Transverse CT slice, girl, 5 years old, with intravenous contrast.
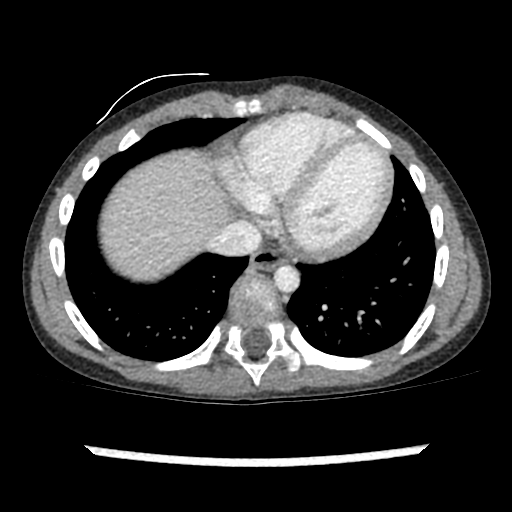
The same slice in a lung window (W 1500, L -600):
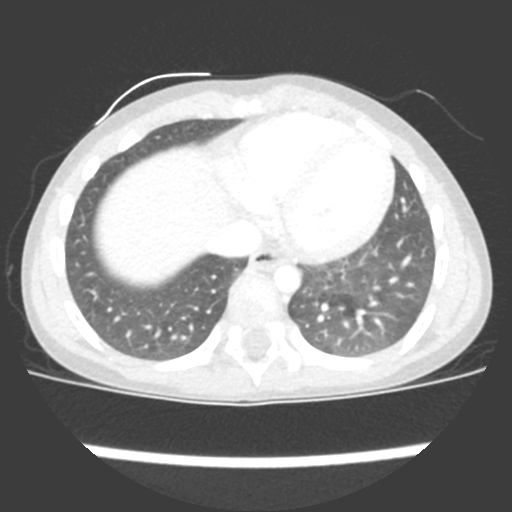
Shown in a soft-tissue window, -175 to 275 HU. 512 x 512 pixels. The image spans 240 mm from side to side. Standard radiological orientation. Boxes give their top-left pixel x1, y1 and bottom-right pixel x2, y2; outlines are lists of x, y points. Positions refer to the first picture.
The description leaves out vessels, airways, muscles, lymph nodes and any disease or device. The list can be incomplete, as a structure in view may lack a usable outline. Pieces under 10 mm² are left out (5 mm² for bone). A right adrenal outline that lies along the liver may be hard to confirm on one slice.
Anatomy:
Spinal canal: outline [251, 327, 261, 327, 265, 329, 270, 335, 270, 346, 262, 354, 249, 354, 242, 347, 241, 335, 246, 329]
Right lung: outline [182, 120, 229, 120, 234, 125, 205, 141, 172, 145, 126, 167, 107, 187, 95, 210, 95, 254, 109, 276, 141, 290, 165, 284, 207, 254, 244, 258, 247, 262, 242, 269, 233, 269, 234, 277, 227, 288, 225, 308, 208, 335, 186, 353, 166, 359, 150, 359, 113, 347, 88, 322, 68, 282, 66, 235, 82, 191, 105, 162, 137, 144, 153, 130]; 34.7 cm²
Left lung: outline [396, 161, 409, 175, 431, 227, 433, 271, 425, 300, 411, 326, 396, 341, 373, 348, 364, 340, 351, 348, 342, 346, 344, 339, 339, 335, 331, 343, 331, 351, 325, 351, 302, 334, 288, 312, 288, 305, 302, 285, 305, 270, 321, 270, 327, 280, 332, 278, 333, 271, 339, 272, 342, 282, 348, 280, 349, 256, 371, 240, 394, 199] with a hole [369, 293, 380, 303, 374, 308, 367, 305] with a hole [323, 301, 330, 306, 330, 318, 318, 324, 315, 318] with a hole [359, 307, 368, 311, 386, 311, 394, 317, 379, 317, 386, 330, 382, 341, 361, 333, 349, 339, 357, 327, 354, 318]; x1=363 y1=314 x2=379 y2=337; 26.7 cm²
Heart: outline [282, 111, 316, 112, 346, 122, 380, 145, 391, 160, 394, 183, 383, 217, 366, 240, 341, 256, 312, 263, 291, 258, 240, 212, 214, 168, 211, 149, 219, 138, 249, 120]; 44.4 cm²
Esophagus: outline [264, 248, 273, 248, 284, 255, 285, 260, 283, 264, 272, 272, 260, 271, 250, 266, 250, 259, 252, 255, 256, 251]; 1.5 cm²
Liver: outline [187, 149, 205, 151, 236, 216, 203, 248, 159, 279, 138, 281, 119, 274, 108, 263, 99, 240, 100, 214, 109, 193, 138, 165, 162, 154]; 27.7 cm²
Bones: outline [55, 237, 61, 240, 63, 245, 64, 265, 60, 275, 58, 275, 55, 272, 49, 256, 49, 243, 52, 238]; x1=59 y1=194 x2=73 y2=224; outline [66, 301, 71, 302, 77, 308, 87, 324, 95, 333, 101, 349, 93, 346, 73, 324, 64, 307, 64, 303]; x1=82 y1=157 x2=99 y2=180; x1=118 y1=129 x2=139 y2=150; outline [217, 326, 219, 327, 220, 332, 219, 340, 211, 351, 209, 359, 205, 363, 178, 370, 160, 370, 156, 367, 158, 364, 185, 356, 196, 350, 206, 341]; outline [271, 323, 280, 323, 283, 326, 283, 338, 286, 344, 299, 355, 300, 362, 298, 367, 291, 371, 290, 364, 292, 361, 286, 356, 277, 355, 268, 364, 260, 376, 259, 382, 256, 384, 244, 367, 225, 350, 229, 340, 229, 331, 233, 326, 236, 326, 240, 330, 240, 346, 244, 351, 241, 360, 244, 363, 264, 364, 269, 360, 267, 351, 272, 344, 271, 332, 268, 327, 268, 325]; x1=235 y1=101 x2=246 y2=115; x1=248 y1=100 x2=260 y2=112; outline [295, 327, 297, 328, 303, 339, 309, 345, 325, 354, 345, 358, 365, 359, 370, 360, 371, 363, 359, 370, 337, 370, 327, 368, 318, 364, 307, 364, 290, 338, 290, 334]; x1=356 y1=119 x2=390 y2=148; outline [432, 304, 434, 306, 434, 313, 428, 326, 408, 350, 403, 353, 400, 353, 406, 336, 427, 307]; x1=409 y1=164 x2=425 y2=191; x1=430 y1=205 x2=443 y2=238; outline [443, 245, 445, 245, 448, 248, 449, 256, 446, 275, 443, 283, 439, 287, 434, 281, 434, 270, 437, 252]
Skin surface: outline [287, 75, 332, 82, 378, 103, 413, 129, 448, 170, 475, 218, 489, 264, 489, 303, 473, 338, 444, 364, 404, 383, 352, 395, 261, 403, 183, 401, 141, 395, 87, 378, 60, 363, 42, 345, 32, 328, 24, 302, 22, 271, 32, 221, 66, 158, 105, 117, 164, 88, 192, 81, 250, 80]